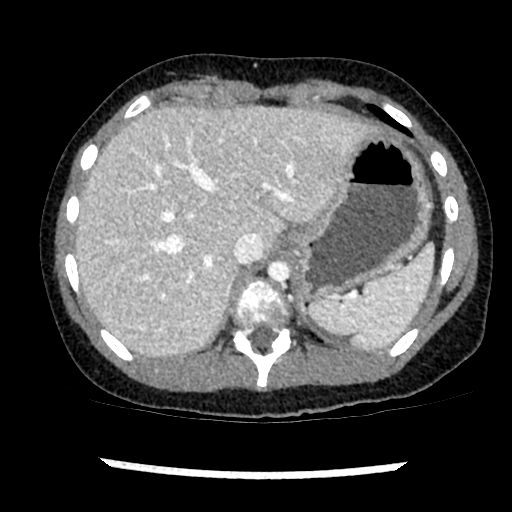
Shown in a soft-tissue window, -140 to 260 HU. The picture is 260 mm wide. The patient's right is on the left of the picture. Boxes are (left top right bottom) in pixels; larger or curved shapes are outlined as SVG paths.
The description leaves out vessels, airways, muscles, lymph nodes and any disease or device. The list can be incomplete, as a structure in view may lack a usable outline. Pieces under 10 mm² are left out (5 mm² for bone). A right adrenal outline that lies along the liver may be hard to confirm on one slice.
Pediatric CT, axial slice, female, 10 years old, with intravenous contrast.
Structures:
[{"structure": "liver", "location": ["outline M244 106L321 111L382 130L370 134L355 148L331 201L315 219L307 223H290L269 252L262 234L245 232L238 236L232 249L238 267L227 280L220 321L205 344L171 355L137 351L102 324L92 310L82 285L76 234L90 173L114 137L129 123L150 112L166 107L217 111Z"]},
{"structure": "right adrenal gland", "location": ["outline M234 273L238 274L230 285L228 292V303L227 307L224 309L223 302L225 293L230 278Z"]},
{"structure": "spinal canal", "location": ["(250 326 274 347)"]},
{"structure": "stomach", "location": ["outline M373 135L398 140L410 148L419 161L429 193L428 232L415 250L393 269L340 292L307 295L301 284L298 228L316 221L325 212L335 198L357 149Z"]},
{"structure": "left adrenal gland", "location": ["(299 294 308 315)"]},
{"structure": "spleen", "location": ["outline M429 242L434 245V261L426 293L410 323L389 345L379 349L358 347L350 342V335L340 336L328 331L308 312L307 306L313 301L361 298L364 284L397 272Z"]},
{"structure": "left lung", "location": ["(372 107 398 126)"]},
{"structure": "bones", "location": ["(65 254 78 291)", "(66 196 80 222)", "(80 145 97 170)", "outline M103 329L115 337L125 346L132 357L130 360H125L121 358L108 346L101 336V331Z", "(125 96 150 117)", "outline M247 329L250 331L245 335V337L250 343L251 350L254 353L262 356H265L273 351L271 345L279 335V332L277 331L286 329L289 332V347L271 365L267 373L266 384L264 386H259L257 384V366L247 355L237 349L233 340L236 332H243Z", "outline M260 282L266 284L274 292L277 293L281 305L275 300H273L268 304V307L258 308L257 312L265 316L266 318L264 320L261 318L258 321L254 320L252 318L254 314L247 308L241 312L243 316L241 317L238 314V303L244 290L251 283Z", "(384 104 411 126)", "(390 329 417 356)", "(431 151 447 176)", "(441 248 454 284)", "(444 196 458 221)"]},
{"structure": "skin surface", "location": ["outline M203 53L333 57L373 64L409 83L452 128L483 184L493 241L492 276L483 337L475 351L461 364L428 388L408 397L283 419L215 417L143 407L108 394L78 368L54 320L40 264V224L54 171L79 127L121 83L163 60Z"]}]